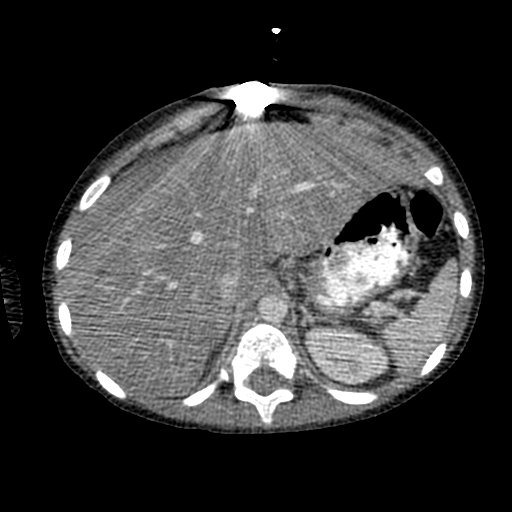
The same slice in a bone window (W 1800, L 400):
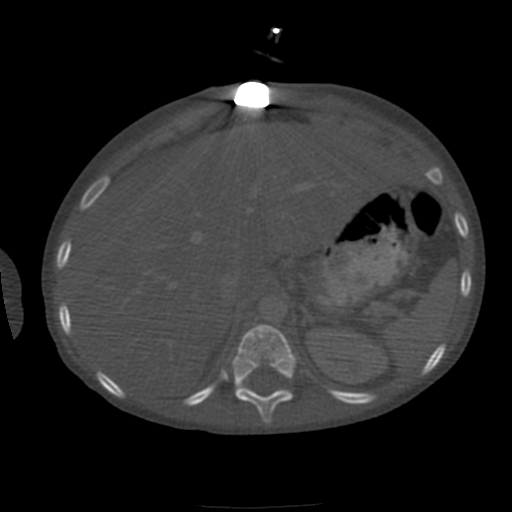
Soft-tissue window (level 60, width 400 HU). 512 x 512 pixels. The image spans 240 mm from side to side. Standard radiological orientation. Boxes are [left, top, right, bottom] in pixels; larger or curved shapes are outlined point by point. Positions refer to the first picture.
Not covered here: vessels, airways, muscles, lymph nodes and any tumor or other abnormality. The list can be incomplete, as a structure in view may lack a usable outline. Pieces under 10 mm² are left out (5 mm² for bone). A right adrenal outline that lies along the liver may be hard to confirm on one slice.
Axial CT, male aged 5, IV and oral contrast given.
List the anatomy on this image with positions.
- Liver: outline 280,121 330,126 381,142 406,156 423,183 378,187 348,212 318,248 276,261 262,280 231,306 203,375 193,389 175,396 160,395 105,373 91,360 78,340 67,295 72,253 92,208 122,173 157,152 228,128
- Spinal canal: [250, 367, 279, 395]
- Left adrenal gland: outline 299,302 312,316 332,317 340,320 340,322 336,323 330,321 313,321 307,322 303,327 301,326 301,323 304,318 304,315 299,306
- Left kidney: outline 337,327 363,332 378,344 386,359 385,368 380,376 368,383 349,384 328,377 317,367 307,347 310,333 316,328
- Stomach: outline 387,188 397,188 407,201 417,237 417,251 412,263 397,280 363,306 351,311 324,307 311,286 318,258 348,217 373,194
- Pancreas: [365, 299, 398, 327]
- Spleen: outline 451,258 456,260 458,270 451,319 424,361 417,367 402,372 384,344 383,332 403,318 421,300 443,265
- Large intestine: [410, 190, 444, 239]
- Bones: [56, 239, 71, 268]; [58, 303, 71, 334]; outline 104,176 107,176 109,178 109,182 103,191 90,206 85,209 81,209 80,202 85,192 96,181; [96, 371, 124, 397]; [184, 384, 215, 405]; [220, 369, 227, 378]; outline 258,324 267,324 280,331 296,357 292,376 288,378 272,367 269,364 270,360 264,357 265,353 262,352 259,365 242,382 245,387 261,396 268,396 278,389 288,390 292,394 290,399 280,401 275,406 270,414 269,422 262,419 254,404 239,399 234,393 236,386 232,360 237,354 242,336; [328, 389, 375, 404]; [422, 344, 445, 374]; [425, 167, 442, 184]; [454, 212, 468, 237]; [460, 269, 471, 296]
- Skin surface: outline 1,255 10,264 17,278 19,296 17,307 15,310 12,310 1,298 2,294 12,305 14,304 14,280 9,269 1,260; outline 258,81 332,84 361,90 402,109 433,134 461,174 479,220 484,279 475,323 461,353 442,375 407,401 367,419 313,430 261,434 217,433 151,421 121,409 95,391 70,369 58,351 46,320 41,289 48,235 77,178 100,150 124,129 162,106 203,90